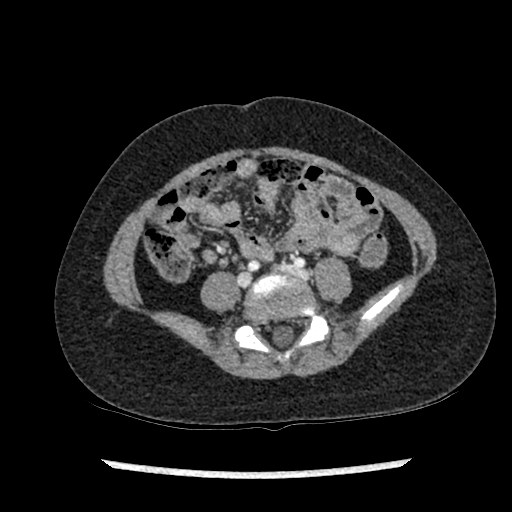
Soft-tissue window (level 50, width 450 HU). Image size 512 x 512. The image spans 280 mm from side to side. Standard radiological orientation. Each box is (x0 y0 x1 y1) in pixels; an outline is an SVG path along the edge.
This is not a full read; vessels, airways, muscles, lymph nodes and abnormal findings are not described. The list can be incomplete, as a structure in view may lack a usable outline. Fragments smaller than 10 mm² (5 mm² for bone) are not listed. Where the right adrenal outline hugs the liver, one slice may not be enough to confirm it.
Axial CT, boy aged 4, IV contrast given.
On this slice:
[{"structure": "small intestine", "location": ["outline M238 156L262 159L288 157L317 164L366 187L381 205L383 217L378 227L365 237L358 251L350 257L316 248L307 254L278 252L270 262L243 257L230 232L217 225L201 223L195 212L189 213L186 219L199 238L196 248L148 218V209L163 192L197 172Z"], "area": "50.3 cm²"},
{"structure": "large intestine", "location": ["(141 224 192 283)", "(359 230 389 270)"], "area": "8.9 cm²"},
{"structure": "bones", "location": ["outline M242 326H249L253 330L254 335L268 350L262 351L240 346L239 342L235 338V333Z", "(254 275 285 294)", "outline M307 308H311L315 316H319L325 320L328 331L324 335L323 339L308 344L300 345L299 343L310 328L312 320L311 315L303 312V310Z", "outline M398 286L400 287L396 296L374 317L370 320L362 318L363 315L376 302Z"]},
{"structure": "skin surface", "location": ["outline M269 97L320 102L363 120L412 158L453 199L477 234L487 256L495 288L493 330L474 370L442 400L402 413L346 421L190 425L150 419L114 407L95 396L70 367L56 329V280L74 226L105 172L137 136L169 116L199 106L241 104Z"]}]